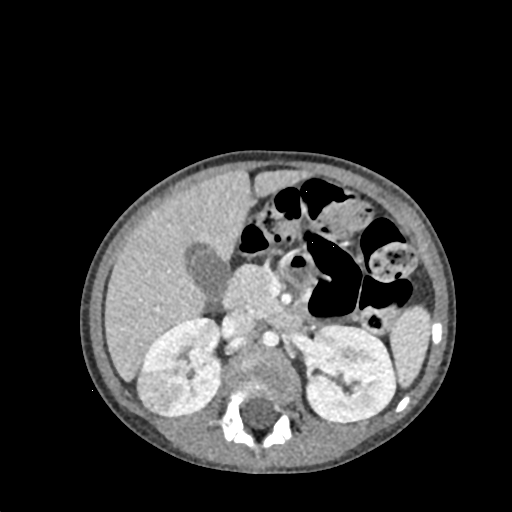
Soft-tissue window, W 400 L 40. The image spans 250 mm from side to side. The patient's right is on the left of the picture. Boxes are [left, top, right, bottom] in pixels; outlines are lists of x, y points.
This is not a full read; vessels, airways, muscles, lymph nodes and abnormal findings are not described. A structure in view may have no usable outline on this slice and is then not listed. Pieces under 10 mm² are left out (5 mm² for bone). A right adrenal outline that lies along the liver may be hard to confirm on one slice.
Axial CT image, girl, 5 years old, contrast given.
Outlined structures:
Liver at outline 235,171 247,174 250,187 260,172 310,173 264,194 251,205 241,223 230,257 206,237 193,237 184,244 181,264 203,300 203,311 160,333 147,347 133,378 124,380 110,358 104,329 108,285 120,253 140,224 168,200 196,184. The right kidney is at outline 197,318 208,318 218,327 218,340 213,351 220,361 216,390 210,400 195,411 175,416 156,413 144,405 137,390 138,375 146,354 165,332. Gallbladder: [183, 238, 229, 299]. Duodenum: [223, 278, 244, 309]; [267, 310, 304, 330]. The pancreas is at outline 246,264 257,265 267,270 272,275 267,288 270,295 282,305 280,310 261,318 254,317 245,310 246,295 243,286 236,275 236,272 239,268. Large bowel at outline 311,177 326,178 360,195 377,214 392,219 417,252 418,263 411,276 413,295 391,326 381,334 366,329 358,318 357,305 364,271 357,233 334,239 304,224 295,240 288,245 280,245 252,257 238,252 238,240 246,220 259,212 277,191. Vertebral canal at [242, 398, 275, 427]. The small bowel is at outline 305,226 344,247 357,260 362,277 355,303 354,321 314,324 295,309 298,302 304,302 308,298 313,286 297,287 289,283 282,276 280,268 288,258 302,250 299,239. Left kidney at outline 330,325 365,330 377,337 387,350 393,367 395,390 387,404 373,415 355,421 332,420 318,414 308,401 307,385 315,375 330,379 347,395 353,393 352,389 358,383 328,363 316,347 319,329. Spleen: [390, 304, 430, 388]. Bone: outline 238,392 245,394 238,404 238,412 243,426 242,429 252,439 252,446 249,446 242,442 236,442 233,439 226,439 223,429 217,424 210,423 214,419 220,420 226,414 228,405 232,400 232,395; outline 284,415 288,419 290,437 286,439 283,443 273,443 265,447 264,441 273,432 274,426 278,420; [396, 397, 408, 411]; [432, 323, 441, 343]. Body surface (skin) at outline 242,150 319,153 354,162 380,174 405,191 420,207 449,263 455,292 456,325 451,358 441,384 422,411 397,434 372,450 334,467 302,473 242,473 209,468 175,457 140,437 116,416 98,392 84,360 80,338 83,287 94,255 115,221 143,193 176,171 212,156.